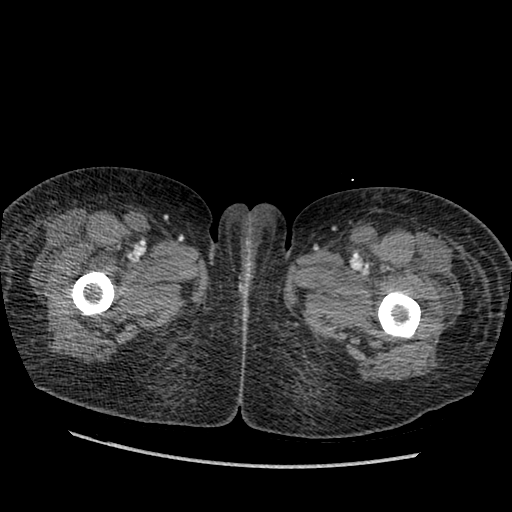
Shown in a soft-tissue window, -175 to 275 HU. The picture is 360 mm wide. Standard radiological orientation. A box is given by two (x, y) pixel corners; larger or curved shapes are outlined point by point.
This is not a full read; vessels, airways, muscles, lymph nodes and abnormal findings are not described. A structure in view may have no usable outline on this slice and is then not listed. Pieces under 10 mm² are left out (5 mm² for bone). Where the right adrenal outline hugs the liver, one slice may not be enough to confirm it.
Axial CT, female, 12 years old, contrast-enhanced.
Outlined structures:
[{"structure": "right proximal femur", "location": ["(72, 271)-(113, 314)"], "area": "7.0 cm²"},
{"structure": "left proximal femur", "location": ["(378, 293)-(420, 337)"], "area": "7.4 cm²"},
{"structure": "skin surface", "location": ["outline (96, 166) (134, 168) (176, 180) (193, 190) (214, 214) (236, 204) (268, 204) (287, 218) (293, 218) (311, 203) (330, 194) (376, 186) (420, 190) (457, 204) (480, 220) (511, 258) (510, 296) (495, 344) (479, 379) (461, 399) (407, 425) (368, 435) (332, 439) (277, 435) (254, 429) (238, 419) (218, 427) (145, 423) (95, 412) (46, 393) (34, 382) (24, 363) (1, 296) (1, 217) (12, 202) (37, 184) (64, 172)"]}]